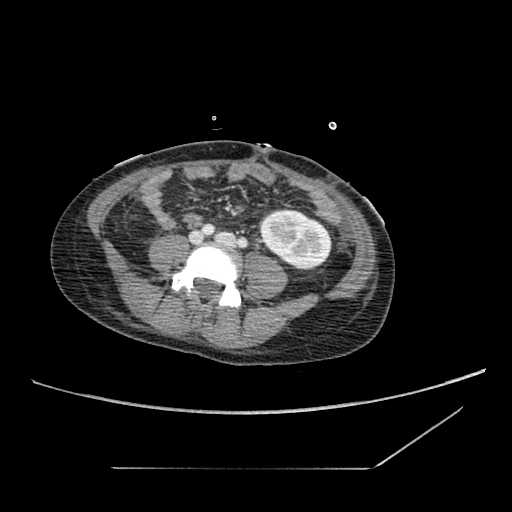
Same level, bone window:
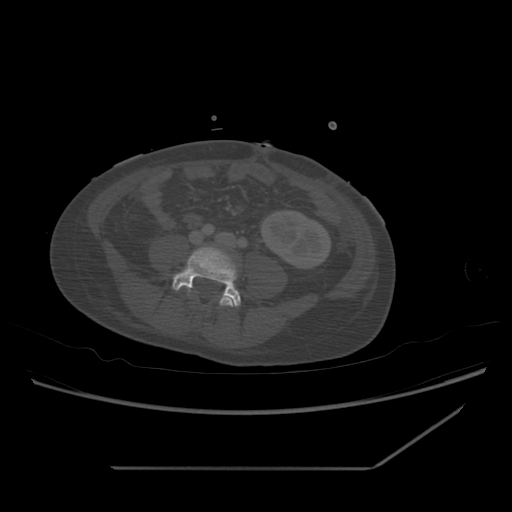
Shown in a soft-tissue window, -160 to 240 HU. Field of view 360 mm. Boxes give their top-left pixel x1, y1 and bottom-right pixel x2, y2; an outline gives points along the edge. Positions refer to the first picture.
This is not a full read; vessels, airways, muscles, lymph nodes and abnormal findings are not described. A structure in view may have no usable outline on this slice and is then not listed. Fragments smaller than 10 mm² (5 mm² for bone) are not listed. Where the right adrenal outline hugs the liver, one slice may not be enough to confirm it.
Transverse CT slice, 15 y, female, IV contrast given.
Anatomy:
Small intestine: outline [164, 168, 171, 168, 172, 172, 165, 179, 161, 186, 158, 195, 158, 201, 163, 209, 173, 217, 175, 221, 175, 227, 173, 229, 166, 229, 162, 227, 154, 216, 143, 206, 138, 193, 139, 185, 146, 178]; x1=181 y1=164 x2=216 y2=181; x1=182 y1=212 x2=204 y2=225; x1=228 y1=162 x2=276 y2=184; outline [291, 177, 312, 184, 321, 189, 332, 198, 338, 205, 340, 210, 340, 217, 338, 221, 329, 222, 319, 218, 315, 213, 315, 207, 311, 198, 299, 187, 291, 185, 286, 182, 286, 179]
Left kidney: outline [278, 210, 298, 211, 317, 221, 325, 229, 329, 236, 330, 247, 329, 253, 322, 263, 311, 268, 296, 267, 268, 248, 261, 236, 261, 223, 267, 215]
Bones: outline [207, 246, 222, 251, 230, 258, 235, 266, 236, 277, 233, 283, 239, 293, 239, 305, 221, 305, 219, 300, 226, 285, 207, 277, 196, 276, 192, 280, 192, 287, 189, 291, 185, 286, 177, 290, 172, 287, 173, 276, 185, 268, 187, 260, 192, 253, 199, 248]
Skin surface: outline [207, 140, 264, 143, 309, 158, 348, 183, 375, 208, 391, 243, 394, 280, 385, 319, 368, 343, 341, 357, 298, 365, 234, 365, 122, 335, 87, 316, 63, 294, 52, 271, 50, 248, 60, 217, 78, 193, 96, 177, 124, 160]